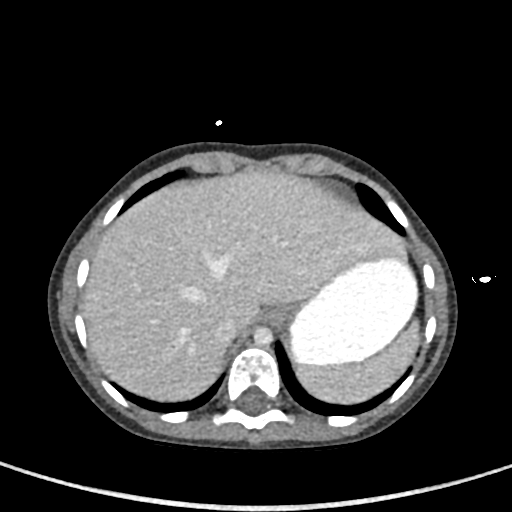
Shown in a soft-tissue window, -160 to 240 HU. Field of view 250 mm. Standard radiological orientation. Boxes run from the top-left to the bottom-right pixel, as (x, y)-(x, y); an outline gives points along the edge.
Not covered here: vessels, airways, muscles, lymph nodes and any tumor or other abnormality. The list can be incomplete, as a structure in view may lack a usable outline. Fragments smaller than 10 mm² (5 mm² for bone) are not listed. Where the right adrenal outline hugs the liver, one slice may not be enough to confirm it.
CT, axial slice, female aged 5, with contrast.
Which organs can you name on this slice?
Liver, right lung, spinal canal, esophagus, left lung, stomach and spleen.
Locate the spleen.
Outline (414, 318) (419, 321) (419, 342) (413, 358) (395, 381) (368, 399) (348, 404) (326, 401) (313, 395) (298, 378) (296, 367) (301, 363) (332, 365) (360, 362) (373, 357).
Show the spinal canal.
At (238, 385)-(269, 416).
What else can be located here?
- Liver: outline (241, 169) (296, 176) (330, 190) (397, 234) (403, 241) (406, 256) (389, 254) (360, 259) (333, 273) (306, 298) (288, 303) (277, 299) (265, 301) (232, 343) (213, 381) (190, 399) (161, 401) (126, 389) (102, 370) (91, 351) (85, 328) (86, 291) (103, 234) (130, 208) (174, 181) (215, 178)
- Right lung: outline (167, 175) (176, 175) (172, 179) (160, 185) (152, 191) (146, 193) (142, 197) (128, 205) (129, 200) (142, 187) (154, 181) (157, 181); outline (214, 385) (216, 387) (214, 393) (204, 403) (195, 407) (178, 409) (175, 411) (150, 409) (137, 403) (129, 397) (129, 395) (131, 395) (136, 398) (146, 400) (148, 402) (154, 402) (156, 404) (182, 404) (185, 402) (189, 403) (196, 400) (205, 394)
- Esophagus: (264, 306)-(285, 325)
- Left lung: outline (278, 346) (285, 355) (295, 381) (309, 396) (320, 402) (335, 406) (356, 406) (368, 402) (386, 391) (389, 392) (383, 399) (372, 407) (364, 411) (352, 413) (349, 415) (326, 415) (308, 409) (293, 397) (282, 378) (280, 365) (276, 354) (276, 349); outline (360, 185) (366, 186) (371, 189) (379, 197) (395, 221) (400, 226) (400, 232) (398, 232) (387, 223) (375, 216) (365, 207) (362, 203) (358, 192) (358, 187)
- Stomach: outline (387, 256) (402, 258) (417, 285) (415, 307) (405, 325) (385, 346) (365, 359) (325, 364) (297, 361) (285, 326) (290, 307) (307, 300) (344, 268)
- Skeleton: (76, 317)-(85, 342); (78, 261)-(87, 284); (104, 201)-(121, 222); (104, 383)-(125, 404); (163, 412)-(185, 422); outline (230, 410) (237, 410) (251, 417) (258, 416) (271, 410) (278, 410) (284, 415) (285, 419) (270, 421) (260, 428) (247, 427) (235, 421) (226, 421) (220, 423) (217, 423) (215, 421) (216, 418) (222, 416); (228, 349)-(278, 398); (329, 416)-(353, 425); (389, 203)-(407, 225); (393, 377)-(412, 399); (424, 266)-(433, 286); (426, 319)-(435, 339)
- Outer skin contour: outline (195, 142) (311, 143) (341, 150) (364, 161) (388, 180) (430, 231) (447, 262) (455, 287) (455, 335) (449, 355) (432, 385) (389, 426) (363, 441) (311, 447) (227, 448) (153, 438) (147, 441) (109, 418) (74, 379) (58, 350) (48, 316) (49, 281) (65, 242) (94, 204) (135, 166) (159, 152)